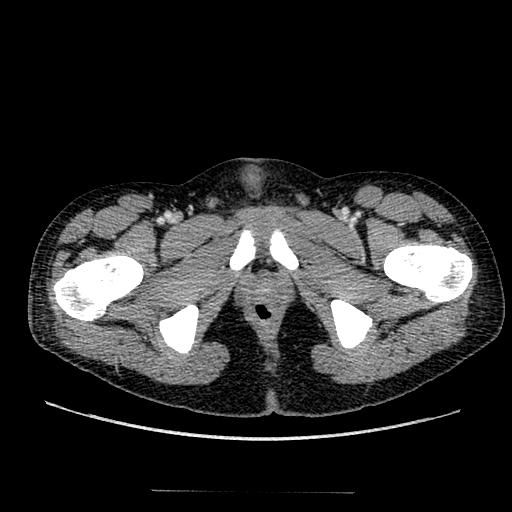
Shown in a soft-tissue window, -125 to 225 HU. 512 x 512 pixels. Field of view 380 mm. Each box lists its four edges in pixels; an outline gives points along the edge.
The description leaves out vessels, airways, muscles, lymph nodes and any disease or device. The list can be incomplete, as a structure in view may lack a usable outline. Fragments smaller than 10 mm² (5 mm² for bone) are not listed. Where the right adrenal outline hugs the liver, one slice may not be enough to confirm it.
CT, axial slice, 15 y, boy, IV and oral contrast given.
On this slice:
| Structure | Location |
|---|---|
| Upper right femur | outline (122, 255) (133, 258) (143, 268) (143, 277) (136, 287) (109, 301) (103, 314) (97, 319) (77, 319) (61, 308) (54, 294) (54, 287) (67, 271) (84, 262) |
| Rectum | left=251, top=301, right=277, bottom=328 |
| Upper left femur | outline (403, 246) (440, 246) (463, 253) (469, 258) (472, 268) (467, 285) (454, 298) (445, 302) (434, 302) (426, 297) (423, 289) (406, 285) (388, 276) (384, 272) (385, 259) (391, 251) |
| Remaining bones | left=160, top=304, right=198, bottom=353; outline (245, 230) (249, 231) (253, 238) (253, 245) (255, 251) (253, 257) (247, 263) (241, 268) (235, 270) (231, 268) (229, 262) (239, 243) (240, 237); outline (275, 231) (278, 231) (283, 235) (287, 246) (296, 257) (298, 263) (294, 269) (289, 269) (273, 257) (270, 250) (270, 241); left=330, top=299, right=371, bottom=348 |
| Body surface (skin) | outline (255, 157) (284, 160) (328, 177) (371, 171) (412, 174) (452, 194) (478, 222) (495, 258) (504, 302) (503, 318) (496, 336) (452, 370) (395, 401) (325, 419) (284, 415) (219, 417) (168, 407) (118, 389) (39, 345) (28, 322) (30, 272) (42, 235) (62, 209) (79, 196) (104, 186) (126, 182) (179, 184) (227, 160) |